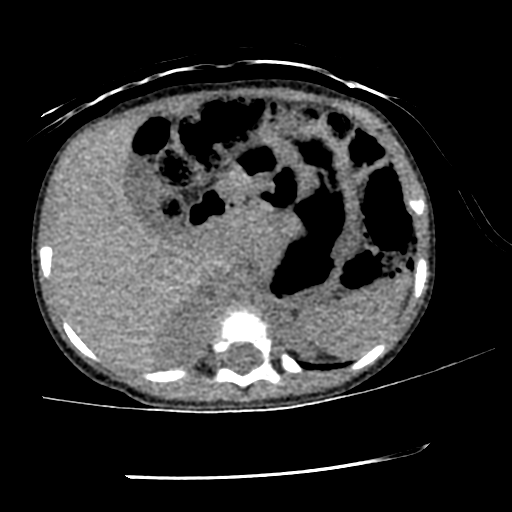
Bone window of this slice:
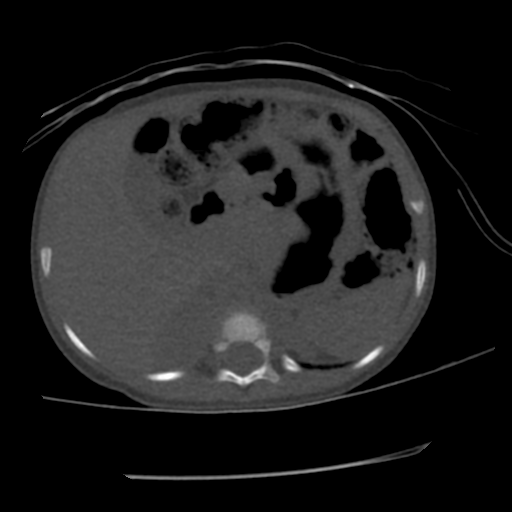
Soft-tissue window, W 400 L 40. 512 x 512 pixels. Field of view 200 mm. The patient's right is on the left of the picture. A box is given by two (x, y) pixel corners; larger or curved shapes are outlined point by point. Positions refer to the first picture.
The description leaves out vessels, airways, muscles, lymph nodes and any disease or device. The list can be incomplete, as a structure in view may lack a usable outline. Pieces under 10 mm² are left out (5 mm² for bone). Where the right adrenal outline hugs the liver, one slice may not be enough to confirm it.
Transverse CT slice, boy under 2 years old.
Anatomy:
- Liver: outline (137, 111) (142, 113) (142, 117) (129, 136) (123, 168) (123, 190) (137, 219) (157, 236) (183, 246) (191, 245) (213, 231) (224, 232) (231, 240) (232, 251) (220, 267) (172, 307) (153, 336) (145, 370) (130, 373) (113, 366) (93, 351) (60, 308) (51, 282) (51, 228) (56, 196) (74, 157) (125, 116); 34.9 cm²
- Gallbladder: outline (130, 156) (146, 162) (152, 168) (159, 183) (159, 194) (154, 204) (155, 214) (163, 222) (179, 228) (184, 240) (182, 242) (172, 240) (154, 231) (142, 221) (134, 210) (125, 187) (125, 171); 3.3 cm²
- Small intestine: (129, 116)-(174, 158); outline (289, 160) (303, 169) (310, 179) (310, 186) (291, 204) (286, 213) (278, 214) (258, 205) (241, 204) (248, 194) (250, 182) (269, 175); 5.4 cm²
- Right kidney: (150, 314)-(204, 369); 3.6 cm²
- Large intestine: outline (222, 96) (321, 103) (350, 114) (372, 130) (395, 163) (411, 210) (417, 235) (412, 275) (380, 281) (359, 293) (337, 294) (334, 291) (353, 204) (338, 150) (329, 141) (310, 132) (272, 135) (243, 143) (216, 176) (182, 192) (186, 204) (182, 219) (176, 222) (163, 219) (157, 209) (162, 185) (153, 159) (170, 140) (178, 118) (190, 106) (205, 98); 31.0 cm²
- Duodenum: outline (230, 170) (238, 172) (246, 181) (247, 187) (242, 200) (234, 207) (214, 218) (199, 239) (193, 241) (186, 239) (183, 232) (183, 225) (188, 217) (191, 202) (204, 189); 3.5 cm²
- Pancreas: outline (244, 207) (255, 207) (270, 212) (280, 218) (285, 225) (285, 236) (271, 260) (263, 283) (258, 275) (256, 265) (235, 248) (231, 236) (223, 229) (209, 229) (211, 223) (216, 219) (231, 210); 4.5 cm²
- Spinal canal: (223, 343)-(261, 374)
- Stomach: outline (291, 134) (315, 136) (335, 150) (341, 162) (351, 211) (337, 270) (330, 282) (317, 293) (279, 303) (267, 293) (266, 278) (287, 237) (287, 215) (310, 190) (312, 179) (299, 163) (290, 158) (254, 178) (241, 173) (232, 161) (236, 152) (246, 144); 15.9 cm²
- Left kidney: outline (279, 314) (285, 314) (296, 322) (302, 334) (316, 349) (315, 358) (307, 357) (297, 353) (288, 348) (282, 342) (274, 323) (275, 316); 1.5 cm²
- Spleen: outline (395, 281) (404, 281) (407, 290) (393, 325) (377, 343) (355, 357) (341, 357) (321, 349) (306, 336) (300, 326) (299, 312) (313, 300) (354, 296) (380, 284); 8.2 cm²
- Bones: (40, 247)-(52, 276); outline (65, 323) (72, 329) (87, 348) (91, 351) (95, 358) (86, 355) (74, 345) (65, 331); (146, 370)-(184, 382); outline (243, 311) (253, 314) (265, 326) (265, 337) (270, 341) (267, 362) (279, 377) (275, 383) (267, 379) (258, 379) (242, 386) (232, 381) (217, 381) (216, 379) (221, 369) (228, 369) (238, 375) (244, 376) (265, 361) (262, 351) (251, 341) (233, 341) (222, 351) (217, 351) (214, 347) (221, 341) (227, 341) (226, 338) (222, 337) (222, 323) (231, 313); (282, 354)-(300, 372); (353, 345)-(383, 369); (410, 200)-(424, 213); (415, 259)-(426, 296)
- Skin surface: outline (242, 78) (297, 78) (324, 84) (372, 104) (389, 121) (405, 143) (421, 175) (431, 206) (435, 240) (431, 293) (417, 326) (399, 352) (370, 379) (338, 397) (301, 407) (243, 413) (178, 413) (154, 409) (85, 375) (62, 352) (48, 330) (32, 279) (32, 224) (38, 194) (54, 155) (68, 135) (117, 102) (180, 82) (216, 83)